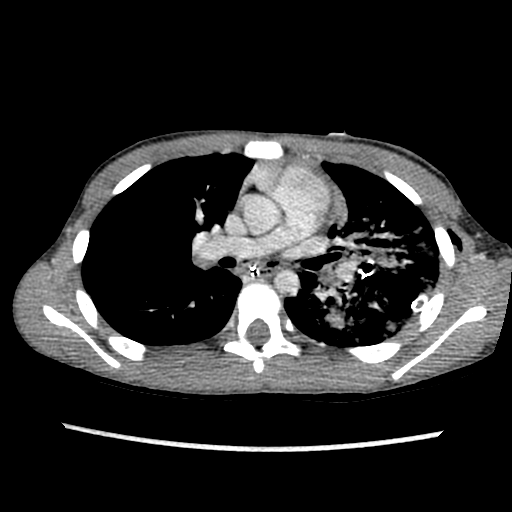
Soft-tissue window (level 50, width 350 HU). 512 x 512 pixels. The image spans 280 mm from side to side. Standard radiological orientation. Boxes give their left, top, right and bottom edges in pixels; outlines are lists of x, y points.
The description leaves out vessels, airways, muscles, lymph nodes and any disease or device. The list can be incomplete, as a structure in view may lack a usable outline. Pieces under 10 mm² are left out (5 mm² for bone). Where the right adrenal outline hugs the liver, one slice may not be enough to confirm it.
Transverse CT slice, boy aged 7, contrast-enhanced.
On this slice:
[{"structure": "right lung", "location": ["outline (214, 153) (241, 154) (253, 161) (224, 221) (198, 231) (191, 240) (191, 261) (195, 266) (208, 270) (219, 263) (241, 281) (231, 314) (218, 332) (199, 341) (148, 345) (131, 339) (104, 319) (84, 287) (82, 261) (90, 240) (90, 228) (113, 197) (154, 167) (177, 158) with a hole (202, 198) (204, 221) (200, 225) (194, 219) (195, 201)"]},
{"structure": "esophagus", "location": ["left=246, top=266, right=272, bottom=278"]},
{"structure": "spinal canal", "location": ["left=247, top=321, right=268, bottom=345"]},
{"structure": "thymus", "location": ["outline (290, 157) (301, 158) (310, 162) (331, 179) (340, 191) (345, 201) (346, 215) (343, 220) (341, 220) (336, 214) (334, 199) (329, 186) (312, 169) (300, 163) (289, 163) (269, 171) (259, 172) (256, 170) (256, 165) (260, 161)"]},
{"structure": "left lung", "location": ["outline (324, 160) (352, 163) (371, 170) (420, 206) (432, 223) (440, 259) (437, 283) (412, 301) (412, 316) (397, 334) (379, 343) (342, 351) (328, 349) (322, 343) (301, 335) (283, 308) (283, 300) (298, 289) (297, 261) (323, 253) (331, 243) (327, 229) (346, 214) (340, 192) (321, 169) with a hole (344, 259) (355, 260) (366, 275) (363, 277) (357, 273) (350, 282) (332, 288) (327, 273)"]},
{"structure": "bones", "location": ["outline (45, 305) (51, 307) (80, 328) (100, 349) (117, 361) (119, 365) (117, 367) (110, 365) (87, 341) (71, 328) (64, 325) (59, 326) (48, 319) (43, 312) (43, 307)", "left=72, top=231, right=89, bottom=262", "outline (78, 291) (81, 291) (86, 294) (95, 308) (96, 323) (94, 326) (92, 326) (85, 319) (79, 308) (76, 298) (76, 294)", "left=110, top=337, right=143, bottom=360", "outline (144, 165) (148, 165) (149, 168) (143, 174) (122, 191) (116, 193) (114, 192) (115, 187) (121, 180) (134, 170)", "outline (251, 284) (267, 286) (278, 297) (280, 306) (276, 314) (279, 318) (281, 334) (286, 341) (293, 344) (298, 350) (296, 355) (286, 352) (277, 353) (270, 357) (259, 355) (258, 357) (263, 363) (263, 368) (259, 372) (254, 369) (254, 360) (248, 360) (224, 349) (227, 343) (233, 341) (240, 343) (244, 339) (256, 352) (262, 354) (264, 351) (263, 345) (270, 339) (269, 326) (259, 317) (248, 325) (243, 335) (238, 332) (238, 298) (243, 289)", "left=246, top=141, right=281, bottom=158", "left=352, top=343, right=398, bottom=363", "outline (386, 173) (394, 175) (405, 182) (416, 192) (421, 200) (418, 203) (412, 201) (388, 180) (386, 177)", "outline (474, 306) (482, 306) (485, 308) (486, 313) (481, 319) (464, 322) (460, 324) (431, 353) (411, 366) (397, 379) (395, 379) (392, 376) (396, 371) (425, 351) (466, 311)", "left=421, top=294, right=442, bottom=329", "left=435, top=228, right=454, bottom=265"]},
{"structure": "skin surface", "location": ["outline (214, 129) (350, 134) (401, 146) (435, 166) (450, 182) (472, 216) (491, 234) (510, 243) (510, 301) (490, 352) (478, 362) (457, 371) (376, 393) (193, 395) (105, 379) (54, 361) (30, 347) (14, 322) (14, 293) (27, 269) (59, 234) (92, 173) (109, 157) (141, 140) (173, 132)"]}]